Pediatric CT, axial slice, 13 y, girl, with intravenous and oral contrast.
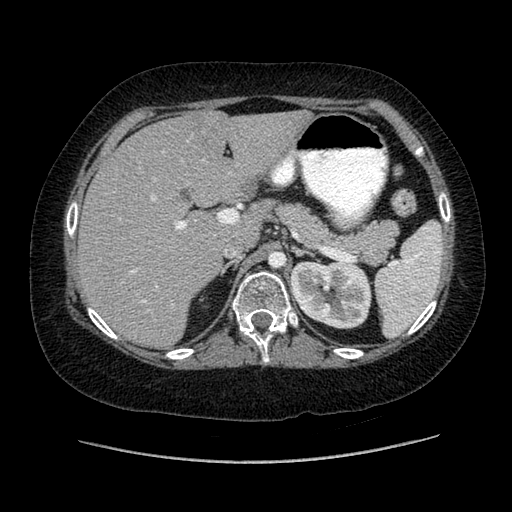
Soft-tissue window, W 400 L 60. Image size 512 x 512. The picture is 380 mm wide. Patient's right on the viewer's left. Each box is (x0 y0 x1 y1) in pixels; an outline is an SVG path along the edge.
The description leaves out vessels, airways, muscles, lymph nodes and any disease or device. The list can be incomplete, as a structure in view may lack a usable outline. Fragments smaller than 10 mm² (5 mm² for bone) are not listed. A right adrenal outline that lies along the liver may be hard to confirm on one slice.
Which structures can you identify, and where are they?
| Structure | Location |
|---|---|
| Vertebral canal | (252 312 272 328) |
| Liver | outline M296 110H310L312 114L269 168L259 199L265 216L260 232L245 248L227 258L191 298L182 337L172 345L154 346L133 341L117 332L93 307L84 287L79 262L78 232L82 206L101 166L129 137L162 120L209 111L239 116Z with a hole M184 187L193 197L189 208L178 194Z |
| Gallbladder | (179 188 192 207) |
| Spleen | outline M429 220H436L441 226V261L437 286L429 302L408 328L399 336L388 338L382 331L374 278L384 266L399 260L402 244Z |
| Stomach | outline M336 114L351 116L372 128L383 140L388 156L383 186L366 215L353 226H343L336 221L327 206L308 190L297 168L293 179L286 185H278L270 177L274 165L315 118Z |
| Pancreas | outline M282 202H291L305 207L331 231L338 234L358 232L374 220L391 218L397 222L399 227L396 243L389 251L384 264L380 266L369 265L350 251L321 243L301 233L278 215L276 206Z |
| Duodenum | (226 191 250 204) |
| Large bowel | (390 189 416 217); (391 164 405 181) |
| Right adrenal | outline M237 257H245L238 263L234 279L231 285L230 282L233 274L234 265L232 264L227 269L224 276L221 275V271L226 263Z |
| Left adrenal | (292 247 312 256) |
| Right kidney | (198 292 207 301) |
| Left kidney | outline M301 262H314L324 267L334 262H347L357 266L365 274L370 289L369 306L364 319L354 326L337 327L314 319L306 313L297 303L291 285L292 272Z |
| Bone | (66 204 77 234); outline M89 309L93 310L105 322L116 337L114 338L109 336L94 323L90 317Z; (167 348 193 359); outline M260 272L272 274L279 279L287 295L288 304L297 318V324L294 325L287 315L285 317L284 331H270L269 327L273 319L270 314L265 311H257L251 316L250 321L253 329L249 333L255 334V338L258 341L260 338L265 340L270 336L267 341L269 357L267 361L262 357L260 346L240 329L233 305L240 285L249 276Z; (334 348 362 358); outline M431 302H435V306L429 317L417 329L409 333L408 332L414 322Z; (416 147 421 154); (439 194 449 221) |
| Body surface (skin) | outline M182 62H328L358 66L384 74L404 86L434 118L461 158L475 193L483 237L485 282L479 311L467 338L430 381L404 397L360 411L325 415L306 413L279 421H227L114 407L81 393L52 368L38 341L30 304V238L36 205L46 177L76 128L105 94L135 74Z |